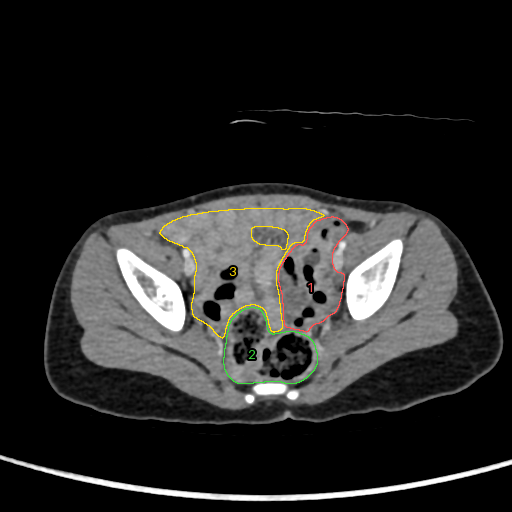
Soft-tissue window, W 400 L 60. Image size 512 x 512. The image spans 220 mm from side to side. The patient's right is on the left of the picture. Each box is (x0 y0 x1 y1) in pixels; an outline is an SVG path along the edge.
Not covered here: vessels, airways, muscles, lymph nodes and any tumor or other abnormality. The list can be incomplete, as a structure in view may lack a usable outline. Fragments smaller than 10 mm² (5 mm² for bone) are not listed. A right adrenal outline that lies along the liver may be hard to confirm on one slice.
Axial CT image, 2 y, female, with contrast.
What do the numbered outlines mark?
1: large intestine
2: rectum
3: small intestine
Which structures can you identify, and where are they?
| Label | Position |
|---|---|
| Small intestine | outline M244 208H306L324 215L309 224L304 240L289 247L277 268L282 328L271 331L265 311L251 304L232 314L222 338L192 314L196 270L192 253L159 232L164 225L182 216Z with a hole M255 226L283 229L288 235L286 247L282 249L278 245L255 241L251 236V229Z |
| Rectum | outline M249 307L262 311L271 333L295 331L313 341L317 364L306 378L296 383H237L227 375L223 357L228 325L238 312Z |
| Large intestine | outline M331 216L341 219L348 228L332 253L334 268L344 274L339 305L334 313L306 332L286 327L278 282L279 268L291 249L306 241L307 232L313 223Z |
| Skeleton | outline M119 249L129 250L177 285L181 292L185 310L184 321L180 329L174 331L161 324L134 296L122 274L117 259Z; (254 383 285 394); outline M398 239L401 241L402 250L389 295L371 315L360 320L355 319L350 313L346 300L349 275L369 257L390 242Z |
| Outer skin contour | outline M258 182L288 183L342 196L400 202L440 220L464 246L495 307L502 344L493 366L474 383L450 395L400 411L361 414L326 422L217 426L136 420L95 411L58 393L44 366L45 327L60 270L83 233L110 214L224 186Z |